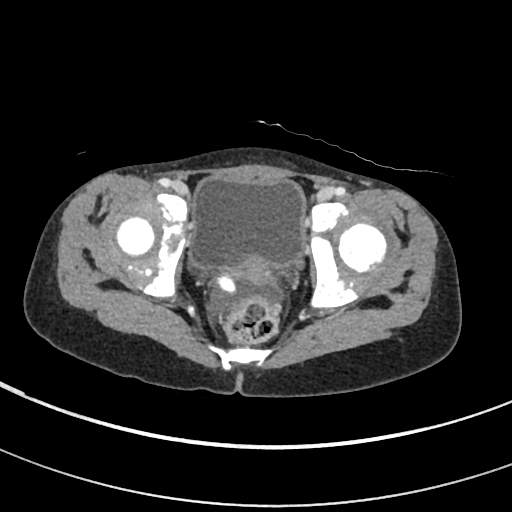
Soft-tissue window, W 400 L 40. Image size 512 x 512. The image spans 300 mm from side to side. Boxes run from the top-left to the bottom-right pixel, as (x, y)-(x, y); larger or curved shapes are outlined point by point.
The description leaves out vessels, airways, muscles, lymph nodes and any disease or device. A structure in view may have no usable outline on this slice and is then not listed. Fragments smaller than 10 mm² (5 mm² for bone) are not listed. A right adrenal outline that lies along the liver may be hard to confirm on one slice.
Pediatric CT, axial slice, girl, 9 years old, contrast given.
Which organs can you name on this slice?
Small intestine, urinary bladder, rectum, uterus and cervix, right femoral head and left femoral head.
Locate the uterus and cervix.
Outline (254, 260) (263, 262) (270, 268) (275, 279) (272, 283) (260, 285) (244, 285) (238, 282) (229, 273) (231, 270) (241, 269) (245, 267).
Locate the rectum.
Outline (251, 294) (267, 298) (280, 309) (281, 316) (277, 333) (273, 337) (259, 343) (231, 344) (224, 331) (224, 322) (234, 306) (242, 298).
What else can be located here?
Small intestine: outline (219, 274) (225, 274) (233, 280) (236, 287) (236, 292) (234, 294) (226, 293) (218, 287) (215, 281) (215, 277)
Urinary bladder: outline (213, 175) (256, 181) (281, 178) (295, 181) (305, 194) (305, 242) (300, 256) (281, 267) (260, 259) (252, 259) (239, 268) (195, 267) (188, 257) (194, 225) (192, 197) (197, 184)
Right femoral head: outline (132, 216) (139, 216) (145, 219) (151, 226) (154, 235) (153, 245) (145, 253) (136, 256) (131, 256) (124, 252) (118, 245) (116, 239) (116, 231) (120, 223) (126, 218)
Left femoral head: outline (362, 223) (376, 228) (382, 234) (386, 243) (386, 252) (377, 266) (364, 272) (358, 272) (351, 268) (341, 258) (338, 244) (340, 237) (345, 230)
Other bones: outline (160, 194) (177, 196) (186, 204) (186, 215) (185, 219) (181, 222) (181, 231) (178, 234) (172, 233) (165, 241) (168, 247) (167, 251) (170, 254) (178, 248) (182, 239) (185, 240) (174, 271) (174, 291) (171, 295) (167, 296) (155, 296) (144, 291) (144, 289) (159, 274) (159, 251) (162, 247) (164, 234) (163, 226) (170, 227) (180, 223) (178, 220) (168, 220) (164, 217) (162, 209) (164, 205) (157, 199); outline (211, 346) (220, 349) (226, 353) (231, 350) (240, 348) (270, 351) (259, 364) (260, 361) (258, 359) (248, 362) (230, 360) (228, 362) (230, 365) (229, 368) (225, 368) (222, 364) (222, 359) (220, 355) (211, 349); outline (314, 237) (324, 239) (329, 243) (338, 273) (337, 279) (343, 282) (343, 288) (345, 290) (350, 289) (355, 293) (357, 296) (355, 299) (333, 307) (318, 307) (312, 304) (317, 283) (316, 266) (311, 249) (311, 242); outline (336, 202) (342, 204) (347, 210) (347, 213) (345, 215) (340, 213) (336, 218) (336, 223) (333, 227) (329, 227) (322, 231) (315, 231) (312, 228) (313, 207) (321, 203)
Skin surface: outline (244, 146) (286, 150) (383, 180) (408, 193) (438, 221) (453, 250) (461, 299) (459, 335) (445, 357) (420, 373) (370, 389) (316, 397) (246, 397) (169, 389) (121, 377) (59, 351) (36, 333) (24, 311) (26, 279) (44, 227) (67, 196) (95, 176) (114, 168)